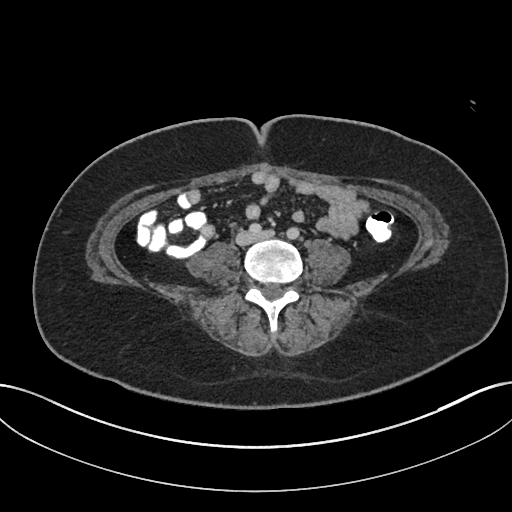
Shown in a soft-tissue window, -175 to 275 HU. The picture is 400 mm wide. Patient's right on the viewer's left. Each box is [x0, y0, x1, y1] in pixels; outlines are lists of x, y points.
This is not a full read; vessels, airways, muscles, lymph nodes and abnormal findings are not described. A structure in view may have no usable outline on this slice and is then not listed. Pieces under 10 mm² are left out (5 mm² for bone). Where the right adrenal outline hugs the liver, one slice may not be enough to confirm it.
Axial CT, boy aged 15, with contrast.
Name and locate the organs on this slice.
Small intestine: outline 153,209 158,212 154,222 155,225 161,222 166,225 176,219 185,217 192,211 200,211 206,216 206,223 215,227 215,233 203,247 186,258 171,258 162,249 149,251 147,246 140,245 137,242 137,226 141,215 with a hole 184,225 195,229 199,233 199,237 187,247 171,244 167,240 166,234 178,233; outline 193,189 199,190 199,201 192,204 188,208 183,209 178,204 178,196 181,193; outline 255,171 285,173 310,183 339,185 351,189 359,199 369,201 371,211 359,222 359,228 355,235 345,240 333,236 315,227 316,221 328,213 329,203 314,193 295,193 295,186 289,184 288,180 283,177 280,179 275,193 260,206 259,216 255,219 248,218 246,206 256,203 267,192 263,183 254,183 251,180; [292, 210, 304, 222]. Large intestine: outline 379,209 386,209 390,211 393,215 394,220 390,225 392,230 391,236 387,240 382,242 377,241 366,229 366,221 369,215. Bones at outline 267,240 285,242 297,250 301,261 301,272 297,277 290,281 261,281 249,274 244,265 247,252 255,244; outline 251,289 259,290 263,297 269,302 281,298 286,292 290,290 293,290 298,295 298,297 294,301 288,302 278,312 277,327 275,330 272,331 266,311 257,303 246,298 246,294. The skin surface is at outline 291,114 343,118 381,126 438,150 461,168 488,203 499,226 509,262 509,289 491,332 462,355 391,389 341,403 296,409 249,411 176,403 130,391 59,359 38,329 32,281 46,224 75,178 112,148 159,128 205,118 241,118 262,124.